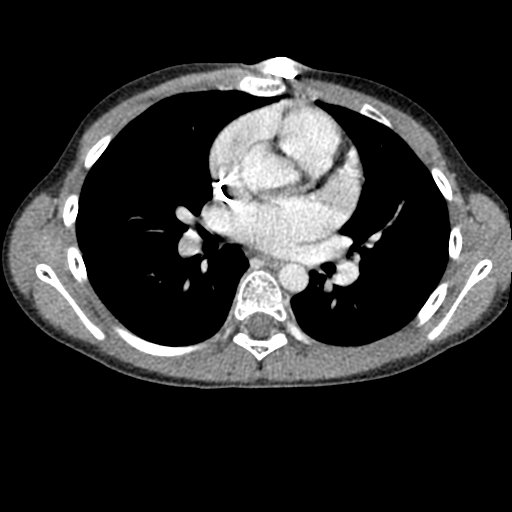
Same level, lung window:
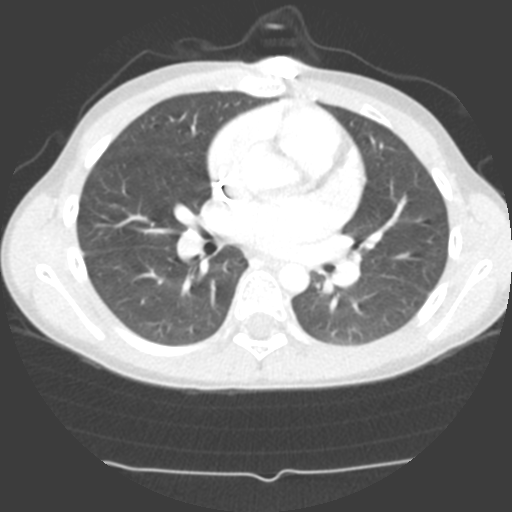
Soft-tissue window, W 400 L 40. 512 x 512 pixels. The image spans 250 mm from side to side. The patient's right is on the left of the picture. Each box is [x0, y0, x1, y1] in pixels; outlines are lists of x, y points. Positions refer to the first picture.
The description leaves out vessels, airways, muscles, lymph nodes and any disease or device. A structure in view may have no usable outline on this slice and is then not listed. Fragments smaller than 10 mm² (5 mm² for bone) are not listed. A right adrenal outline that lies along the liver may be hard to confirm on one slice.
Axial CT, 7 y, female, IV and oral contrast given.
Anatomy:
The right lung is at outline 210,89 234,89 275,100 233,119 213,140 208,156 212,196 198,215 183,206 177,208 176,216 187,226 179,240 178,251 185,257 200,251 202,241 197,227 201,226 239,245 249,265 239,280 227,317 216,333 190,345 162,345 143,339 126,328 93,290 76,239 79,194 90,168 128,122 165,97. Heart: outline 285,99 313,104 339,125 357,152 362,181 352,212 333,233 301,249 271,253 233,240 214,220 209,159 217,135 229,123. Spinal canal: outline 255,313 264,313 273,318 273,330 268,337 257,338 253,337 250,334 248,329 248,320. Esophagus: [250, 251, 275, 269]. Left lung at outline 322,103 357,112 397,134 426,167 447,207 447,262 438,283 404,326 360,345 336,345 315,339 301,328 291,304 292,298 308,285 310,273 322,273 322,266 326,263 335,267 323,283 326,292 335,286 352,284 360,274 360,255 350,248 353,240 341,230 358,205 365,181 364,169 356,146 338,122 321,107 with a hole 376,231 382,233 381,237 367,248 365,241. Bones: outline 40,264 48,266 53,271 63,288 82,313 101,332 102,337 96,337 84,324 68,300 54,286 42,280 38,276 36,268; [63, 197, 77, 224]; [68, 248, 85, 278]; [86, 137, 108, 165]; outline 123,332 126,332 152,344 170,348 182,348 184,350 181,353 174,355 155,355 148,353 129,343 122,336; outline 239,334 244,334 250,339 257,341 267,341 273,336 281,334 284,336 285,342 261,358 258,358 248,349 235,341 235,337; outline 263,272 269,273 280,284 281,305 285,316 282,319 278,319 263,311 256,311 240,319 236,315 239,289 245,278 253,274 260,274; outline 249,76 255,78 277,80 282,84 283,89 279,93 273,95 258,95 252,93 243,89 240,86 242,80; [363, 105, 387, 123]; outline 442,285 445,286 445,295 443,300 431,316 427,320 422,321 420,317 420,312 422,308 432,293; outline 452,309 452,313 445,326 435,337 431,338 429,336 430,333; [433, 170, 451, 197]; [449, 229, 461, 256]; outline 483,260 488,260 491,263 489,271 484,277 473,284 459,300 459,297 474,268 478,263. Skin surface: outline 273,58 378,82 408,97 435,119 470,167 510,212 510,300 499,315 468,340 395,375 355,383 285,388 179,387 137,379 60,343 33,323 1,278 1,235 24,198 53,166 92,108 124,84 170,66 197,62 246,63.